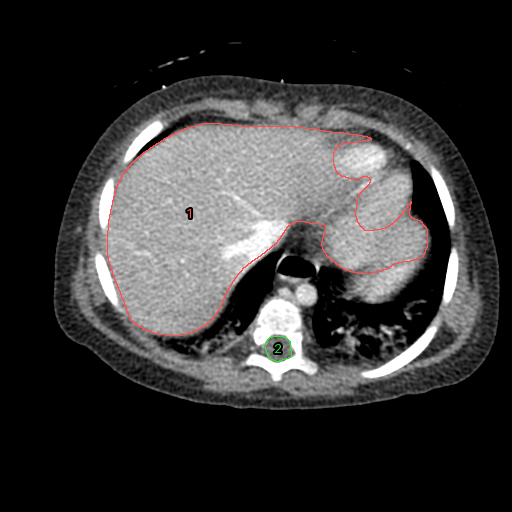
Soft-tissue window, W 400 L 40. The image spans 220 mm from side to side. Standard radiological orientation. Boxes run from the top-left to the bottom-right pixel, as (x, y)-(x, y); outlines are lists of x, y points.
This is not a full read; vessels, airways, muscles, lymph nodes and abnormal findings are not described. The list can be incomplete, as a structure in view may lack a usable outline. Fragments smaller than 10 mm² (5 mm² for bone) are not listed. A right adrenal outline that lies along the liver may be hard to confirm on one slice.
Axial CT image, female under 2 years old, IV contrast given.
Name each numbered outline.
1: liver
2: spinal canal
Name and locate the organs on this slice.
[{"structure": "spinal canal", "location": ["outline (271, 336) (283, 336) (290, 341) (290, 357) (279, 361) (275, 361) (268, 357) (265, 350) (265, 342)"]},
{"structure": "right lung", "location": ["(150, 132)-(167, 144)", "outline (272, 253) (279, 254) (281, 259) (289, 257) (291, 260) (291, 272) (289, 274) (282, 273) (277, 275) (272, 289) (264, 297) (251, 322) (244, 330) (237, 332) (228, 322) (223, 323) (220, 321) (222, 315) (240, 280) (258, 262)"]},
{"structure": "left lung", "location": ["outline (413, 161) (418, 162) (433, 181) (449, 229) (450, 249) (441, 300) (431, 321) (413, 341) (400, 341) (391, 329) (384, 327) (377, 335) (378, 351) (367, 356) (359, 349) (360, 336) (365, 330) (356, 315) (356, 305) (389, 300) (421, 267) (429, 247) (428, 230) (413, 209) (410, 170)"]},
{"structure": "heart", "location": ["outline (367, 142) (397, 150) (408, 167) (412, 185) (411, 195) (401, 210) (389, 222) (377, 227) (365, 227) (358, 217) (360, 197) (370, 187) (373, 179) (366, 174) (351, 176) (342, 173) (336, 162) (336, 154) (342, 146)"]},
{"structure": "esophagus", "location": ["outline (289, 252) (303, 252) (315, 255) (319, 262) (318, 273) (307, 281) (287, 281) (283, 279) (276, 272) (275, 269) (276, 265) (282, 256)"]},
{"structure": "liver", "location": ["outline (202, 123) (295, 126) (370, 137) (368, 140) (342, 143) (333, 153) (333, 163) (339, 174) (370, 179) (357, 198) (357, 221) (365, 230) (384, 228) (411, 201) (409, 214) (427, 229) (427, 247) (423, 256) (372, 273) (349, 271) (323, 251) (323, 224) (296, 221) (286, 228) (274, 245) (242, 269) (226, 292) (220, 308) (204, 326) (182, 335) (154, 333) (138, 326) (128, 316) (107, 256) (108, 219) (114, 192) (124, 171) (143, 152) (175, 132)"]},
{"structure": "spleen", "location": ["outline (412, 263) (418, 263) (419, 265) (405, 283) (387, 299) (380, 301) (362, 301) (353, 297) (346, 289) (344, 283) (344, 278) (346, 276) (370, 276)"]},
{"structure": "bones", "location": ["(95, 254)-(117, 304)", "(99, 179)-(113, 228)", "outline (156, 121) (158, 121) (161, 124) (160, 130) (147, 141) (130, 159) (125, 161) (124, 158) (126, 152) (133, 141) (143, 130)", "outline (274, 299) (282, 299) (289, 302) (297, 309) (300, 324) (295, 331) (301, 335) (301, 358) (314, 369) (313, 372) (311, 373) (299, 368) (290, 368) (283, 372) (279, 379) (275, 380) (263, 367) (247, 363) (253, 354) (278, 363) (294, 356) (296, 353) (289, 339) (284, 334) (272, 333) (260, 344) (256, 343) (254, 339) (254, 332) (260, 326) (258, 318) (261, 311)", "outline (433, 326) (435, 327) (435, 331) (431, 339) (426, 346) (407, 363) (396, 370) (381, 376) (366, 377) (363, 375) (364, 372) (377, 369) (397, 357) (414, 344) (428, 329)", "(432, 169)-(454, 225)", "(444, 251)-(458, 302)"]},
{"structure": "skin surface", "location": ["outline (212, 74) (366, 86) (407, 100) (444, 130) (475, 182) (489, 221) (498, 262) (497, 328) (486, 357) (471, 374) (430, 391) (362, 405) (286, 410) (236, 408) (189, 401) (142, 386) (112, 369) (69, 337) (61, 327) (54, 308) (54, 260) (63, 211) (80, 167) (105, 129) (136, 100) (171, 82)"]}]